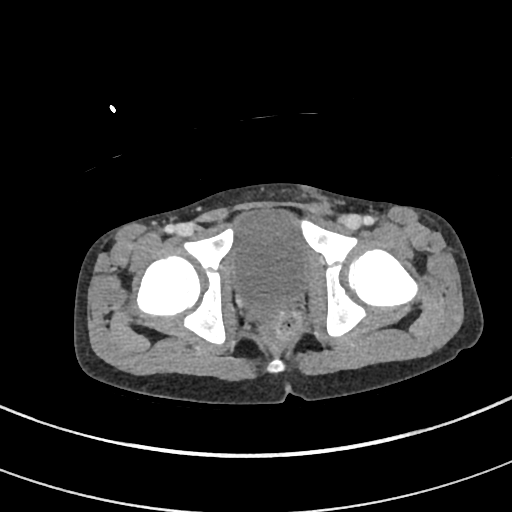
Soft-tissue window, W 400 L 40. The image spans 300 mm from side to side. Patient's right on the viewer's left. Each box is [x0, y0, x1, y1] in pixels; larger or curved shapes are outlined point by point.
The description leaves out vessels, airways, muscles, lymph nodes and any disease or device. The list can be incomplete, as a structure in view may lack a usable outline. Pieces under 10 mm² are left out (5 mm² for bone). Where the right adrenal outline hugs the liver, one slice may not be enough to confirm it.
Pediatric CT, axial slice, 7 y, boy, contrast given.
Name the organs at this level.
Urinary bladder, rectum, right femoral head and left proximal femur.
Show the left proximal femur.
Outline 370,250 387,252 396,259 412,278 416,286 416,292 411,299 396,305 375,305 361,299 350,287 349,271 351,264; 9.7 cm².
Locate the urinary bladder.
Outline 264,209 284,209 296,216 306,250 306,286 296,299 284,307 268,314 256,314 245,308 236,288 234,220 243,212; 23.1 cm².
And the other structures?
- Rectum: outline 288,311 294,311 301,314 302,326 299,332 281,351 274,353 257,335 255,331 256,324 262,318; 4.8 cm²
- Right femoral head: outline 171,256 185,260 194,269 199,283 199,292 195,302 183,311 172,314 154,314 143,311 138,306 137,297 144,274 154,262; 9.9 cm²
- Other bones: outline 227,229 230,229 232,231 232,243 228,251 219,261 216,269 212,267 203,267 201,263 184,247 184,244 187,242 196,242 202,239 210,238 220,234; outline 207,271 216,272 220,279 221,314 225,338 219,344 208,341 184,325 185,318 199,307 204,294 209,287; [267, 360, 282, 371]; outline 303,221 308,221 325,230 343,236 355,238 356,243 346,254 342,261 335,261 329,264 324,256 320,252 316,251 307,242 301,226; outline 337,265 341,267 338,273 339,284 343,288 345,294 355,304 363,309 365,315 345,333 340,336 332,336 328,333 326,324 328,309 326,271 328,268
- Skin surface: outline 279,182 422,208 446,221 463,247 479,299 482,327 476,341 447,363 386,387 331,399 292,398 258,405 192,403 149,397 101,383 83,370 74,346 76,287 84,258 100,237 125,223 185,206 224,190